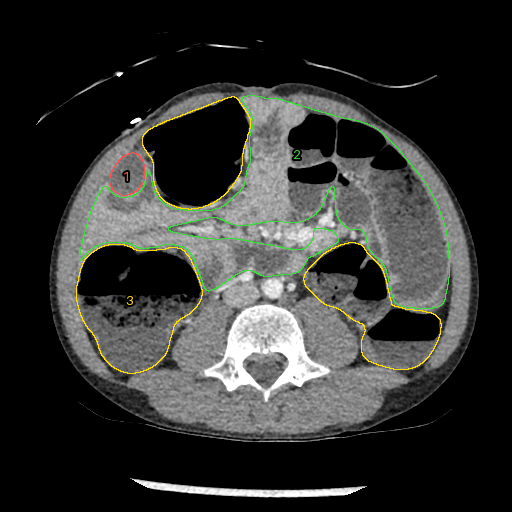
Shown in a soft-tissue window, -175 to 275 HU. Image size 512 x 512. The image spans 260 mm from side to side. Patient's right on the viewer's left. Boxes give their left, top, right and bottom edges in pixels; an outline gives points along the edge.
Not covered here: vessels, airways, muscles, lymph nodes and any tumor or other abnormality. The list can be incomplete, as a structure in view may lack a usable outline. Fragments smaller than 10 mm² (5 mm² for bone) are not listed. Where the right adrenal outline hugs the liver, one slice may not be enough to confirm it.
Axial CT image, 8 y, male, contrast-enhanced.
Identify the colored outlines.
1: gallbladder
2: small intestine
3: large intestine
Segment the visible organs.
Gallbladder: left=109, top=152, right=144, bottom=195. The small intestine is at outline (247, 95) (278, 98) (367, 123) (381, 131) (399, 149) (429, 188) (445, 226) (449, 277) (441, 305) (414, 308) (394, 302) (386, 270) (369, 250) (364, 233) (360, 229) (347, 228) (338, 219) (332, 186) (316, 214) (303, 221) (235, 225) (208, 217) (168, 228) (193, 236) (236, 238) (291, 249) (304, 248) (311, 241) (314, 228) (332, 230) (338, 241) (309, 257) (295, 273) (263, 276) (245, 270) (208, 291) (203, 286) (194, 259) (178, 245) (140, 248) (125, 242) (106, 242) (92, 248) (79, 260) (87, 220) (103, 186) (117, 196) (131, 196) (142, 188) (149, 169) (157, 196) (166, 205) (185, 210) (218, 208) (238, 192) (244, 184) (250, 161) (249, 135) (253, 121) (241, 99). Large intestine: outline (108, 244) (124, 244) (137, 250) (181, 248) (191, 259) (201, 285) (199, 303) (174, 325) (165, 355) (155, 365) (140, 372) (120, 371) (104, 359) (78, 309) (76, 285) (82, 263) (91, 252); outline (231, 96) (239, 100) (250, 118) (237, 179) (223, 196) (203, 207) (180, 208) (165, 202) (154, 185) (153, 163) (142, 145) (143, 134) (166, 120); outline (348, 242) (361, 244) (380, 265) (393, 305) (431, 312) (440, 319) (438, 340) (429, 356) (419, 365) (393, 369) (368, 361) (361, 352) (364, 326) (339, 309) (321, 302) (305, 286) (303, 277) (307, 269) (326, 251). The skeleton is at outline (265, 304) (283, 308) (294, 317) (306, 355) (329, 370) (305, 380) (300, 386) (289, 381) (284, 383) (272, 389) (267, 400) (264, 398) (264, 391) (272, 386) (288, 365) (287, 357) (279, 351) (269, 350) (265, 354) (252, 352) (242, 362) (243, 368) (261, 389) (251, 384) (241, 384) (230, 391) (218, 377) (204, 373) (204, 370) (224, 358) (228, 336) (236, 318) (247, 308). Outer skin contour: outline (216, 83) (246, 86) (305, 83) (340, 93) (419, 147) (450, 186) (467, 222) (475, 250) (478, 272) (475, 322) (467, 347) (449, 376) (429, 396) (407, 411) (369, 429) (311, 441) (239, 441) (180, 433) (152, 425) (113, 403) (79, 373) (66, 354) (52, 315) (49, 273) (56, 231) (74, 188) (100, 151) (132, 124) (187, 90).